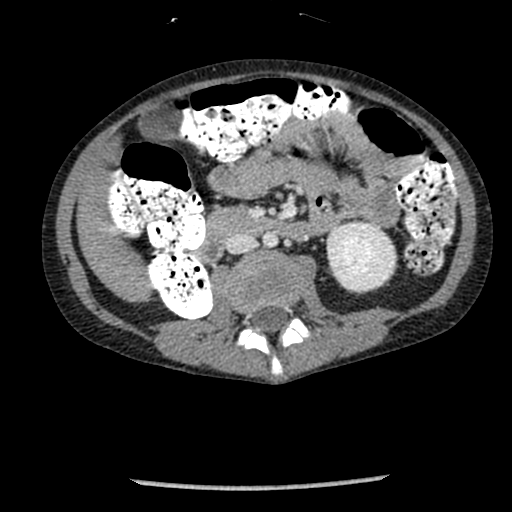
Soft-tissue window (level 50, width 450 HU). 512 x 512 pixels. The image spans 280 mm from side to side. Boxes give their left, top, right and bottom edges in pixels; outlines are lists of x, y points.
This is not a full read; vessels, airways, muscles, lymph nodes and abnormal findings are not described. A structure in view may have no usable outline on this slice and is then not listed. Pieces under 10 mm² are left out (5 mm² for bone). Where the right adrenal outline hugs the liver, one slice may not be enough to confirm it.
CT, axial slice, 9 y, female.
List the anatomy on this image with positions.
[{"structure": "liver", "location": ["outline (117, 133) (121, 136) (107, 185) (106, 212) (115, 231) (142, 260) (149, 274) (151, 295) (137, 302) (115, 294) (94, 273) (84, 256) (77, 231) (77, 196) (82, 179) (97, 153)"]},
{"structure": "large intestine", "location": ["outline (137, 140) (167, 144) (187, 160) (193, 186) (203, 205) (201, 214) (205, 231) (199, 245) (185, 252) (205, 268) (212, 295) (211, 308) (201, 317) (185, 318) (168, 307) (155, 289) (148, 270) (154, 248) (146, 231) (138, 238) (125, 237) (118, 232) (110, 217) (108, 191) (114, 168) (124, 147)", "outline (270, 76) (329, 84) (350, 98) (351, 107) (344, 113) (330, 109) (309, 120) (290, 115) (274, 138) (248, 148) (232, 161) (202, 156) (194, 144) (180, 139) (183, 115) (174, 104) (176, 100) (198, 88)", "outline (434, 150) (445, 155) (453, 174) (456, 190) (455, 222) (451, 237) (443, 249) (441, 267) (435, 273) (420, 276) (412, 273) (404, 260) (404, 248) (413, 238) (404, 224) (404, 213) (396, 197) (395, 186) (404, 174) (423, 163)"]},
{"structure": "gallbladder", "location": ["left=138, top=104, right=181, bottom=140"]},
{"structure": "duodenum", "location": ["left=198, top=230, right=224, bottom=263", "outline (268, 220) (281, 223) (304, 221) (309, 224) (312, 231) (310, 234) (304, 235) (301, 240) (298, 241) (289, 236) (281, 235) (271, 229) (262, 228) (260, 226) (261, 224)"]},
{"structure": "pancreas", "location": ["left=207, top=207, right=261, bottom=236"]},
{"structure": "small intestine", "location": ["outline (366, 105) (383, 106) (394, 111) (420, 134) (425, 144) (423, 160) (401, 174) (394, 184) (400, 215) (393, 225) (382, 227) (366, 219) (347, 217) (325, 233) (317, 234) (309, 220) (306, 190) (297, 182) (284, 181) (250, 197) (230, 197) (209, 186) (208, 176) (213, 168) (239, 160) (254, 148) (268, 144) (289, 118) (312, 121) (330, 111) (347, 114)"]},
{"structure": "left kidney", "location": ["outline (356, 221) (372, 224) (384, 232) (391, 240) (396, 255) (392, 275) (378, 287) (364, 292) (350, 291) (339, 283) (329, 266) (326, 250) (328, 235) (332, 229) (341, 224)"]},
{"structure": "bones", "location": ["left=238, top=329, right=268, bottom=353", "left=272, top=357, right=281, bottom=373", "left=282, top=319, right=308, bottom=346"]},
{"structure": "skin surface", "location": ["outline (243, 59) (301, 60) (360, 72) (416, 102) (442, 122) (462, 144) (473, 160) (487, 193) (493, 239) (489, 268) (481, 291) (453, 326) (395, 351) (290, 382) (266, 384) (196, 375) (132, 359) (90, 341) (67, 321) (46, 280) (42, 261) (42, 221) (50, 188) (69, 152) (99, 121) (153, 84) (188, 70)"]}]